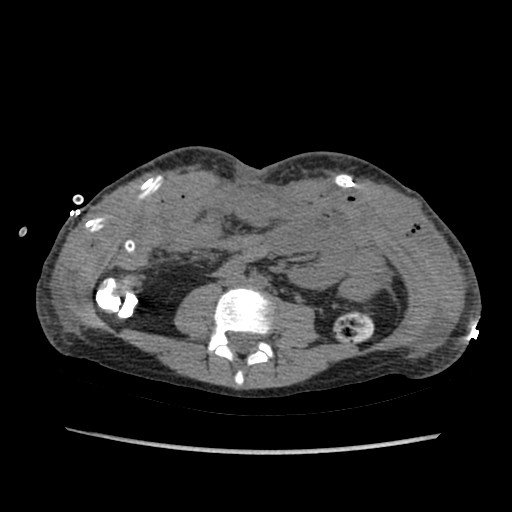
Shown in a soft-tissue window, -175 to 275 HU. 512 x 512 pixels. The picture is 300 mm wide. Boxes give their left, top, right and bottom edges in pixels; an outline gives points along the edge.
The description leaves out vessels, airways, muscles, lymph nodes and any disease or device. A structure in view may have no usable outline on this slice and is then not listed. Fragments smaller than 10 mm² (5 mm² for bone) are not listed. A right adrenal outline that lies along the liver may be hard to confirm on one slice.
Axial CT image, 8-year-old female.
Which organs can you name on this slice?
Large intestine and small intestine.
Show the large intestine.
Outline (109, 275) (114, 275) (121, 278) (129, 283) (134, 289) (138, 298) (138, 302) (131, 319) (121, 318) (107, 313) (96, 305) (94, 300) (94, 293) (100, 281); outline (369, 305) (373, 305) (377, 308) (377, 314) (374, 319) (374, 331) (371, 337) (366, 341) (358, 344) (347, 344) (338, 341) (332, 334) (332, 328) (335, 320) (347, 312).
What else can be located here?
Small intestine: outline (256, 184) (339, 214) (382, 253) (391, 268) (391, 281) (370, 298) (356, 301) (340, 297) (337, 285) (322, 290) (300, 287) (274, 262) (265, 258) (256, 260) (241, 273) (216, 278) (213, 274) (232, 254) (219, 249) (181, 252) (155, 249) (135, 283) (114, 264) (121, 251) (131, 253) (137, 248) (134, 232) (161, 214) (208, 194)
Bones: outline (239, 288) (252, 290) (265, 300) (263, 317) (267, 328) (264, 332) (227, 330) (224, 335) (227, 341) (227, 348) (231, 353) (231, 356) (227, 358) (211, 349) (210, 341) (216, 331) (215, 315) (220, 299) (231, 290); left=236, top=373, right=242, bottom=382; left=248, top=344, right=271, bottom=363
Skin surface: outline (186, 146) (215, 148) (259, 167) (318, 150) (348, 154) (374, 164) (416, 192) (463, 247) (479, 287) (481, 310) (477, 328) (459, 358) (440, 373) (423, 379) (392, 374) (283, 397) (231, 397) (138, 377) (60, 352) (48, 340) (40, 324) (36, 288) (48, 253) (66, 219) (75, 208) (84, 205) (121, 176) (165, 152)